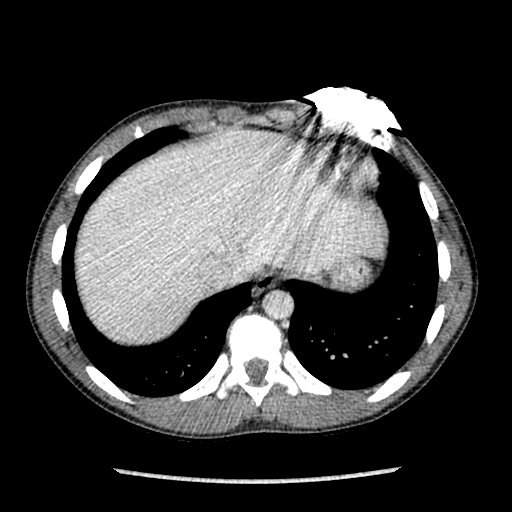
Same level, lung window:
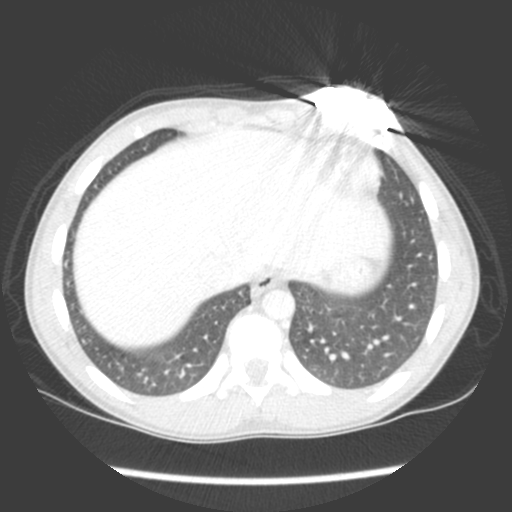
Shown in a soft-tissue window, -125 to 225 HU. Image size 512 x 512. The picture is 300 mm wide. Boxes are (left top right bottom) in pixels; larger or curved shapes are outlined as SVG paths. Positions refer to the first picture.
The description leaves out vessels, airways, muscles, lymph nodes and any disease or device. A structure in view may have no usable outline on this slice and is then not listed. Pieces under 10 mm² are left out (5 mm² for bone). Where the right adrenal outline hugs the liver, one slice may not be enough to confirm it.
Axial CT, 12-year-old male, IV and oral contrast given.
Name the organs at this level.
Right lung, liver, spinal canal, esophagus, left lung, heart and stomach.
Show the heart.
At (312 142 379 187).
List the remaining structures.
Right lung: outline M161 128H173L181 134L122 169L91 200L81 216L71 253L79 311L109 343L134 352L170 340L198 307L213 296L246 284L250 302L230 319L213 363L199 380L174 393L145 395L113 381L82 348L64 297L63 270L68 264L64 259V249L78 205L104 165L133 142Z
Liver: outline M232 130L275 132L297 141L307 153L314 170L327 184L347 198L373 209L380 217L387 241L385 250L374 257L365 254L335 267L310 272L287 270L265 263L244 279L206 295L171 333L157 341L128 344L111 339L94 324L80 293L76 248L86 214L99 196L131 168L161 154L211 140Z
Spinal canal: (244 360 267 378)
Esophagus: (253 270 279 293)
Left lung: outline M376 150L390 156L409 177L427 215L437 256L435 298L421 341L394 371L363 387H338L310 372L290 343L288 334L296 301L288 284L294 280L329 294L359 296L371 290L384 275L390 261L392 230L377 196L384 173Z
Stomach: (330 259 370 287)
Bones: (52 226 65 262); (52 291 67 327); outline M98 158L100 160L99 168L93 178L81 191H76V183L79 177L84 170Z; outline M90 367L96 369L105 376L125 396L126 399H119L100 387L89 375L88 368Z; outline M245 316H259L273 323L279 332L280 354L283 357L288 352L291 353L301 366L329 391L320 394L300 389L292 394L286 384L274 381L257 404L239 383L229 385L226 382L232 369L229 366L214 390L195 399H183L182 394L197 384L222 355L228 359L231 357L232 328Z with a hole M253 357H260L268 363L266 386L256 388L247 384L248 377L243 365Z; outline M401 372H406L409 375L400 387L382 399L376 401L370 400V397L391 377Z; outline M422 184H424L427 187L435 201L437 207V215L435 217H431L429 215L422 200L420 193V186Z; outline M440 306L443 308V318L437 333L433 339L429 340L427 337L428 325L435 311Z; (438 243 450 278)
Skin surface: outline M334 86L361 90L387 106L401 133L445 187L469 234L477 264V296L461 336L440 368L417 393L391 413L362 427L328 435H257L223 441H184L148 433L98 407L63 375L45 352L34 332L26 305V273L32 244L42 216L64 177L108 129L143 108L202 98L255 102L291 100Z